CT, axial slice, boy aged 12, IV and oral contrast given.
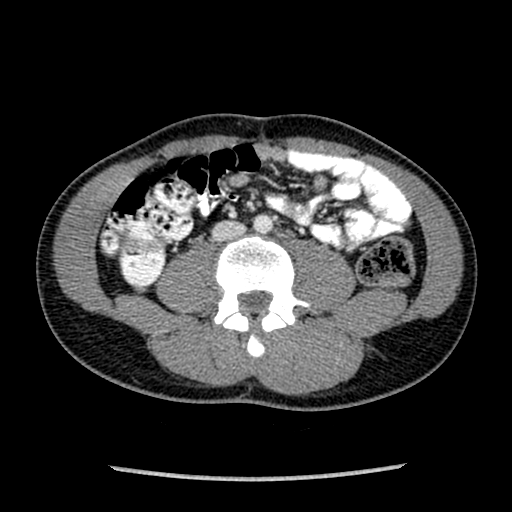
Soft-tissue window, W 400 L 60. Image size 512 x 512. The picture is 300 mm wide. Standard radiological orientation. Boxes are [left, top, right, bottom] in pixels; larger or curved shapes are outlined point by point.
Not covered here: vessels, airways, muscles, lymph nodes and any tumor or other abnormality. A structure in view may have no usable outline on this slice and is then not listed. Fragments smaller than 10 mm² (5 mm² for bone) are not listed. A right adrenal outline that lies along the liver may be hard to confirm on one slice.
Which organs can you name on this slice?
Large intestine and small intestine.
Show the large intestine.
Outline 142,172 148,174 152,185 162,176 176,178 193,190 197,201 192,211 194,224 190,234 167,245 161,274 138,295 127,284 120,264 102,254 97,245 114,202 128,183; outline 391,235 401,236 412,245 415,259 415,277 413,281 400,287 367,285 359,282 355,275 355,265 358,258 377,242.
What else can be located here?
Small intestine: outline 241,142 342,155 364,162 384,174 404,195 413,212 411,223 407,230 393,231 365,242 351,254 326,245 303,226 269,209 264,203 263,191 274,190 304,203 328,193 332,184 319,193 314,192 310,186 315,173 308,173 286,161 272,160 265,160 259,171 248,173 245,185 226,188 239,196 237,201 223,199 207,217 202,217 196,207 198,196 195,190 179,178 163,172 167,160 204,154 with a hole 362,194 367,203 366,209 349,207 343,211 339,222 318,223 313,220 313,214 321,203 352,201
Bones: outline 254,236 271,241 286,252 294,274 291,293 308,305 296,304 292,307 292,324 266,331 262,327 262,319 269,313 273,295 264,289 240,292 237,295 238,311 247,318 248,328 245,331 225,328 222,322 217,324 214,321 218,303 224,294 216,279 218,261 228,244; [247, 335, 264, 356]
Skin surface: outline 214,113 254,116 313,114 339,120 409,158 449,194 465,218 473,238 477,282 465,329 454,349 433,372 414,385 382,399 329,411 293,411 251,403 186,403 145,395 108,381 83,366 60,344 42,311 36,282 38,240 55,201 82,172 111,153 179,120